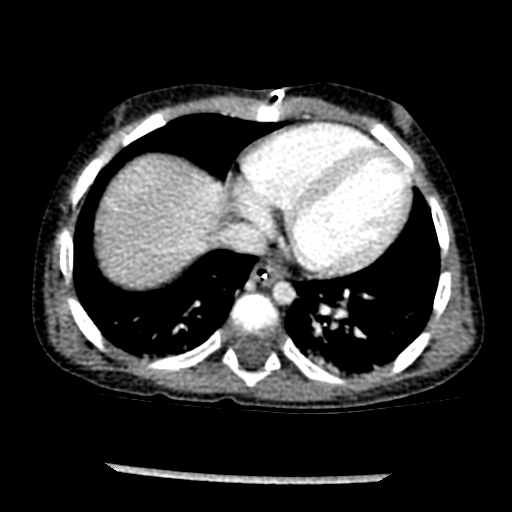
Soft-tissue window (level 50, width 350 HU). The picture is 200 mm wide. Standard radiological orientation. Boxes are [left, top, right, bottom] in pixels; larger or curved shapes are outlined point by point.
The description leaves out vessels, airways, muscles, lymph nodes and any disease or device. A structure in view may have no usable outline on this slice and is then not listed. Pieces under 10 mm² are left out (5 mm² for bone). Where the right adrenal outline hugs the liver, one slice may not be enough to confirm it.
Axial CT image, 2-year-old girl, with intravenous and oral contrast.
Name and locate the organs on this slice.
Right lung: outline 192,114 219,114 249,122 273,123 277,127 244,146 223,177 185,155 170,151 147,150 127,159 106,182 93,211 90,252 94,265 99,275 114,288 124,293 140,294 167,289 212,252 227,250 254,256 256,260 245,281 234,290 224,320 202,342 135,353 112,342 88,314 78,296 74,281 76,225 96,178 120,152 169,122 with a hole 194,299 199,299 202,304 192,313 188,330 171,336 169,329
Liver: outline 149,152 171,153 197,164 222,183 229,195 229,204 209,241 171,282 150,291 134,291 116,283 101,270 94,251 93,229 100,202 113,178 133,159
Nipple region of the right breast: [112, 100, 129, 127]
Heart: outline 318,121 350,126 370,138 404,169 412,185 408,217 384,251 356,271 327,279 307,278 268,236 234,213 228,186 232,165 250,144 286,126
Spinal canal: [234, 335, 270, 365]
Esophagus: [254, 266, 274, 286]
Left lung: outline 417,191 429,209 439,247 437,283 431,309 421,330 390,359 374,357 367,367 348,366 336,361 332,357 326,331 341,330 347,336 366,342 377,338 347,321 351,318 351,296 368,302 378,298 363,289 354,291 345,286 334,299 321,291 317,294 315,309 307,313 307,336 299,343 295,341 286,328 286,317 292,305 302,299 297,284 345,278 369,267 392,247 399,246
Nipple region of the left breast: [390, 102, 415, 133]
Skeleton: [60, 232, 72, 278]; [69, 300, 100, 347]; outline 107,156 108,159 102,164 84,192 74,203 72,201 74,190 85,169 93,161 99,160; [123, 114, 164, 144]; outline 216,332 219,333 219,346 209,352 195,364 180,367 177,369 160,368 154,366 154,364 161,360 179,356 194,350 208,341; outline 229,350 233,352 236,358 237,368 240,371 247,374 259,374 262,372 267,373 257,380 253,385 248,385 245,380 240,375 237,374 229,364 224,361 226,353; [233, 294, 275, 328]; [257, 106, 279, 120]; [265, 355, 279, 370]; outline 288,339 291,341 301,355 313,365 319,367 329,375 336,378 338,381 331,382 307,376 299,366 285,353 283,348; outline 376,124 381,125 409,155 412,161 412,167 408,172 405,170 407,164 402,161 371,132; [395, 334, 428, 371]; [429, 199, 449, 250]; [434, 274, 450, 311]
Outer skin contour: outline 310,82 343,84 388,98 413,117 439,153 463,210 483,306 483,337 469,363 454,377 428,391 353,411 317,415 270,413 228,403 192,405 158,397 128,395 93,385 61,369 46,354 36,334 32,319 32,268 38,230 52,189 70,154 90,127 121,102 158,88 180,84 219,84 269,89